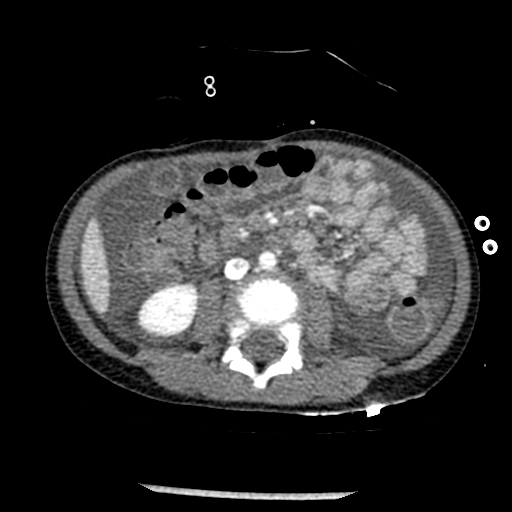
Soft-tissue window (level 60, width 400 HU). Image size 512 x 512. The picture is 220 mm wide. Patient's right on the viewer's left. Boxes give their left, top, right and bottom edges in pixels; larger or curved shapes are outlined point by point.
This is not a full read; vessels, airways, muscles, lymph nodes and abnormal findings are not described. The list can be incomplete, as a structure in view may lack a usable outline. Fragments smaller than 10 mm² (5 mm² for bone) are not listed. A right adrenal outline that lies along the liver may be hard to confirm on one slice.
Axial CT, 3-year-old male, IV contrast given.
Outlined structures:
The liver is at left=81, top=216, right=109, bottom=315. Large intestine at outline (288, 144) (314, 149) (319, 155) (315, 168) (278, 189) (217, 207) (193, 243) (192, 253) (176, 262) (182, 273) (179, 281) (153, 289) (141, 273) (125, 265) (124, 249) (128, 243) (138, 239) (141, 224) (157, 218) (166, 205) (176, 201) (204, 172) (213, 167) (246, 162) (259, 152); left=387, top=294, right=445, bottom=343. Right kidney: left=138, top=284, right=197, bottom=335. The gallbladder is at left=150, top=164, right=182, bottom=195. Small intestine: left=198, top=223, right=237, bottom=264; left=241, top=213, right=267, bottom=230; outline (324, 155) (371, 162) (375, 169) (373, 178) (389, 187) (389, 201) (397, 209) (397, 215) (402, 219) (416, 214) (422, 223) (427, 246) (426, 272) (413, 277) (415, 291) (403, 295) (392, 290) (386, 306) (380, 311) (350, 303) (331, 289) (312, 283) (297, 263) (297, 252) (290, 244) (273, 243) (265, 238) (280, 229) (304, 228) (316, 239) (317, 260) (345, 272) (377, 249) (361, 235) (358, 226) (340, 226) (331, 222) (332, 212) (337, 207) (335, 203) (328, 200) (315, 202) (301, 194) (303, 182) (316, 170). Bones at outline (286, 322) (294, 322) (299, 325) (297, 347) (298, 353) (301, 356) (301, 366) (298, 369) (293, 367) (290, 373) (273, 375) (266, 380) (264, 387) (260, 388) (254, 385) (254, 380) (250, 376) (231, 369) (229, 367) (230, 363) (223, 360) (227, 350) (233, 345) (236, 346) (242, 357) (252, 365) (254, 373) (256, 375) (263, 374) (272, 364) (279, 361) (287, 350) (288, 340) (279, 329) (281, 324); left=231, top=320, right=248, bottom=341; left=238, top=278, right=297, bottom=324. Skin surface: outline (318, 128) (352, 132) (403, 154) (444, 189) (475, 229) (480, 272) (477, 316) (463, 352) (440, 381) (413, 399) (374, 413) (308, 416) (234, 411) (167, 403) (139, 395) (100, 376) (71, 352) (50, 312) (45, 288) (45, 262) (50, 236) (60, 211) (89, 176) (120, 156) (151, 146) (203, 139) (271, 142).